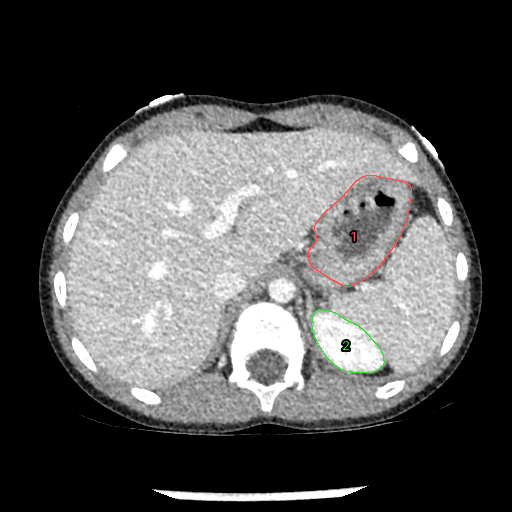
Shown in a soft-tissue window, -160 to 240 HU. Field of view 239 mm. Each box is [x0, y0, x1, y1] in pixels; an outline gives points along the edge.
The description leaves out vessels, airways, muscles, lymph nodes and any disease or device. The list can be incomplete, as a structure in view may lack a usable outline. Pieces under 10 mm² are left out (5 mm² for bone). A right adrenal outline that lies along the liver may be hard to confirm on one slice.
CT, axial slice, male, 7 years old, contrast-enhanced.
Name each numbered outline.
1: stomach
2: left kidney
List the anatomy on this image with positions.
- Liver: outline 316,127 354,134 385,147 421,185 373,172 359,175 315,219 293,249 282,252 250,281 235,271 217,273 213,278 213,290 224,303 217,338 200,364 177,384 168,388 143,387 114,375 96,361 80,341 72,323 66,272 74,236 84,212 125,158 150,138 191,129 246,133 302,131
- Spinal canal: outline 259,352 272,352 279,355 284,360 285,364 283,369 277,377 270,380 262,380 255,377 248,369 248,358 252,354
- Pancreas: outline 303,268 307,268 316,272 337,285 339,289 332,293 323,293 316,290 304,277 302,273
- Left adrenal gland: [302, 286, 313, 323]
- Stomach: outline 365,175 402,180 409,184 409,209 399,238 380,265 361,281 342,285 312,267 307,254 316,240 314,225 317,220 356,180
- Left kidney: outline 318,309 335,312 361,327 381,349 383,365 372,372 350,372 334,365 325,356 312,332 312,315
- Spleen: outline 425,215 431,215 440,226 451,254 454,306 447,330 428,361 416,371 400,376 392,371 384,350 372,335 357,322 332,309 329,298 338,292 375,288 410,224
- Skeleton: [54, 272, 66, 306]; [63, 213, 78, 242]; [72, 338, 96, 371]; [103, 144, 126, 171]; [131, 387, 160, 404]; outline 262,302 279,306 292,316 297,324 304,352 299,370 303,380 302,387 298,389 299,384 295,381 284,388 274,398 269,411 262,409 260,399 250,389 240,387 229,378 233,371 231,345 239,317 246,308 with a hole 263,347 277,350 288,358 288,368 283,382 266,387 247,379 249,373 245,368 245,361 250,353; [376, 380, 404, 398]; [399, 142, 417, 162]; [437, 198, 452, 225]; [440, 321, 459, 354]; [455, 253, 467, 279]
- Outer skin contour: outline 176,94 219,96 248,102 277,102 313,95 346,96 398,116 430,143 461,201 475,239 481,270 481,304 472,339 454,371 433,393 397,417 366,428 309,432 259,426 227,434 196,435 156,431 139,425 100,404 76,383 50,343 40,308 39,270 46,232 66,190 102,140 145,105